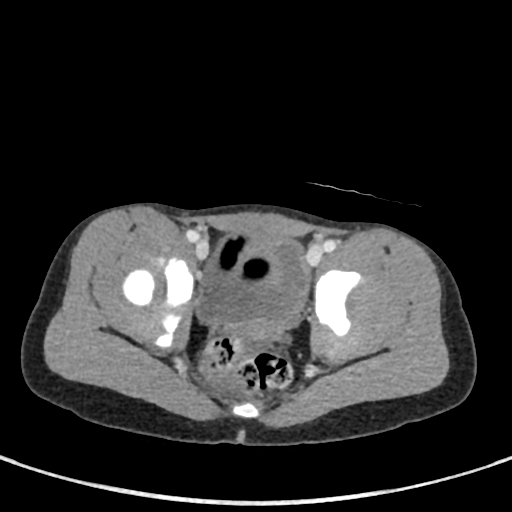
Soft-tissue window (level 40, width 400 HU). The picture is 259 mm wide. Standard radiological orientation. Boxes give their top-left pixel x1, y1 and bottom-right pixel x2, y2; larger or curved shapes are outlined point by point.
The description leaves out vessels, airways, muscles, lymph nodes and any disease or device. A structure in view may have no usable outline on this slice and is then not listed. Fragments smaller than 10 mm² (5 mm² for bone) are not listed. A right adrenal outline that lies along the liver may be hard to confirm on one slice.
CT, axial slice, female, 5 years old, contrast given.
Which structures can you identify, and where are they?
[{"structure": "right femoral head", "location": ["x1=122 y1=269 x2=154 y2=305"]},
{"structure": "urinary bladder", "location": ["outline [281, 240, 299, 241, 307, 261, 309, 293, 305, 305, 296, 316, 283, 321, 259, 317, 208, 320, 200, 316, 199, 301, 208, 263, 213, 274, 220, 280, 247, 286, 268, 284, 273, 280, 277, 269, 272, 245]"]},
{"structure": "rectum", "location": ["outline [224, 334, 235, 336, 253, 347, 266, 348, 284, 356, 293, 371, 289, 386, 277, 396, 256, 398, 237, 393, 216, 382, 206, 367, 204, 349, 213, 338]"]},
{"structure": "small intestine", "location": ["outline [257, 228, 289, 236, 275, 240, 270, 244, 270, 254, 274, 266, 272, 278, 265, 283, 250, 284, 217, 276, 212, 266, 212, 251, 218, 237, 228, 232, 250, 232]"]},
{"structure": "uterus and cervix", "location": ["x1=235 y1=319 x2=284 y2=340"]},
{"structure": "other bones", "location": ["x1=157 y1=315 x2=178 y2=345", "x1=165 y1=259 x2=192 y2=305", "x1=235 y1=404 x2=256 y2=415", "x1=316 y1=270 x2=359 y2=335"]},
{"structure": "skin surface", "location": ["outline [134, 203, 182, 208, 266, 204, 334, 220, 385, 224, 413, 236, 437, 254, 457, 285, 475, 345, 476, 370, 469, 393, 458, 405, 440, 415, 380, 436, 283, 449, 194, 446, 149, 440, 90, 423, 49, 403, 29, 387, 21, 366, 24, 331, 48, 268, 64, 239, 81, 221, 101, 210]"]}]